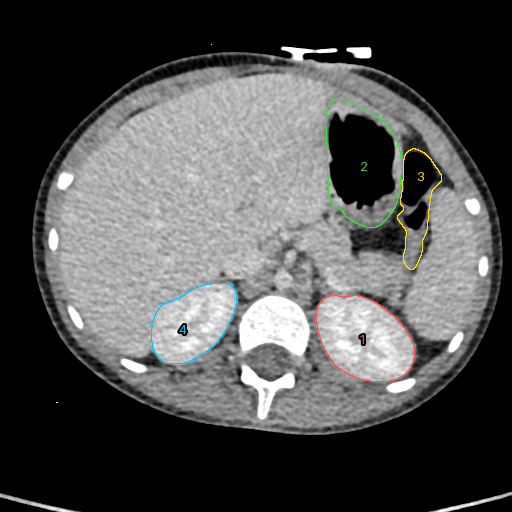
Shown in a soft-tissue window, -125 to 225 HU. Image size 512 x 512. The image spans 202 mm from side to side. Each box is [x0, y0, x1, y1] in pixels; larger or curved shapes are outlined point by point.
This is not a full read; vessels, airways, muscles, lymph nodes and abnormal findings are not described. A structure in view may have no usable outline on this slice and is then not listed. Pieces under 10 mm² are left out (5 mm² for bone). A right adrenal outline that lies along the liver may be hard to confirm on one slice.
Axial CT image, girl aged 7, with contrast.
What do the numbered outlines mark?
1: left kidney
2: stomach
3: large intestine
4: right kidney
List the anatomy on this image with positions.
- Spinal canal: [250, 344, 289, 377]
- Liver: outline 262,74 297,75 332,84 389,115 404,125 409,134 402,133 359,103 340,96 331,98 324,107 326,197 320,214 306,223 283,226 254,247 230,253 215,279 199,283 161,302 151,317 147,352 137,357 126,354 105,341 91,327 72,299 64,280 61,224 72,182 88,157 121,125 140,112 224,80
- Spleen: outline 441,187 449,188 457,195 471,222 476,241 477,269 474,297 464,321 450,337 433,340 413,329 404,317 403,304 416,270 431,244 431,202 435,191
- Stomach: outline 334,99 349,101 383,120 399,146 401,175 397,202 389,216 376,227 352,221 332,204 328,195 325,116 329,103
- Pancreas: outline 317,222 330,222 343,227 349,235 349,252 355,259 358,258 359,252 370,251 395,256 401,261 407,272 408,281 403,288 398,307 392,306 380,295 354,289 332,275 322,275 319,272 310,250 301,237 307,226
- Large intestine: outline 412,148 424,152 431,159 441,174 441,181 431,192 427,230 422,240 421,255 416,266 409,269 403,261 406,231 397,219 397,215 403,209 400,204 403,159 405,153
- Left adrenal gland: [314, 278, 329, 292]
- Right kidney: outline 210,283 230,284 236,293 235,308 224,333 212,347 190,361 163,362 155,354 151,342 152,321 157,309 197,286
- Left kidney: outline 332,294 343,297 358,295 372,300 402,324 414,347 413,362 404,375 390,381 370,381 349,375 334,365 321,343 316,324 318,304
- Bones: [49, 230, 58, 249]; [58, 173, 72, 189]; [68, 306, 82, 327]; [121, 359, 145, 372]; outline 267,296 285,298 296,304 302,311 309,333 305,348 300,355 273,341 260,343 246,350 242,349 240,324 243,316 254,303; outline 244,365 247,366 259,378 268,382 275,381 287,373 290,373 293,376 294,383 291,387 280,387 274,392 268,410 263,418 260,418 258,416 258,390 251,384 245,383 241,379 243,370 242,367; [387, 379, 414, 392]; [449, 332, 462, 351]; [465, 199, 479, 214]; [479, 257, 487, 275]
- Skin surface: outline 210,52 271,52 297,61 368,64 420,94 441,115 477,165 493,197 501,228 503,267 499,293 487,330 467,364 445,387 418,407 384,423 327,435 292,435 200,423 169,415 125,395 93,373 60,338 42,300 32,259 34,206 52,157 85,116 131,79 161,64